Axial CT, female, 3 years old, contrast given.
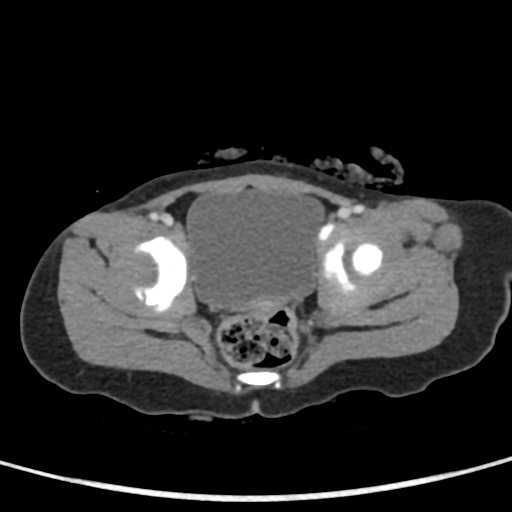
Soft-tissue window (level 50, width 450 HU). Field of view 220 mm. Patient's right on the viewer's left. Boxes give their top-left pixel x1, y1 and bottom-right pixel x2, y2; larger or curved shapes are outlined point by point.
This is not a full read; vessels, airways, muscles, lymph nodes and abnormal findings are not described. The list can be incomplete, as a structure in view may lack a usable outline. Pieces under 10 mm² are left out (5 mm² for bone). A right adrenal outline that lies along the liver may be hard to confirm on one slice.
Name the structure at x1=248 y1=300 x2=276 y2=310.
Uterus and cervix.
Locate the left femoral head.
At x1=352 y1=243 x2=382 y2=275.
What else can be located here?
Urinary bladder: outline [242, 189, 300, 194, 322, 205, 323, 215, 314, 239, 315, 282, 309, 293, 237, 305, 215, 305, 202, 300, 197, 294, 187, 229, 189, 210, 193, 202, 204, 194]
Rectum: outline [282, 306, 291, 308, 295, 315, 297, 348, 293, 360, 277, 369, 247, 370, 233, 366, 223, 355, 216, 339, 223, 320, 239, 314, 262, 312]
Other bones: outline [157, 237, 168, 239, 182, 253, 186, 263, 186, 278, 182, 289, 173, 298, 170, 305, 161, 311, 157, 310, 154, 305, 148, 305, 146, 303, 146, 294, 144, 292, 145, 289, 151, 288, 157, 283, 159, 277, 158, 264, 150, 253, 138, 249, 141, 244]; x1=239 y1=372 x2=278 y2=384; x1=320 y1=225 x2=333 y2=239; outline [340, 242, 343, 245, 343, 253, 341, 256, 342, 266, 348, 281, 354, 286, 353, 289, 345, 290, 338, 281, 338, 279, 333, 274, 329, 277, 326, 275, 324, 264, 326, 254]
Skin surface: outline [252, 160, 301, 164, 401, 195, 413, 193, 435, 198, 471, 198, 510, 206, 511, 316, 489, 351, 468, 369, 415, 393, 353, 393, 289, 415, 239, 423, 204, 423, 150, 415, 105, 397, 68, 391, 49, 381, 31, 363, 24, 350, 20, 317, 32, 273, 53, 240, 79, 218, 149, 180, 185, 168, 211, 170]